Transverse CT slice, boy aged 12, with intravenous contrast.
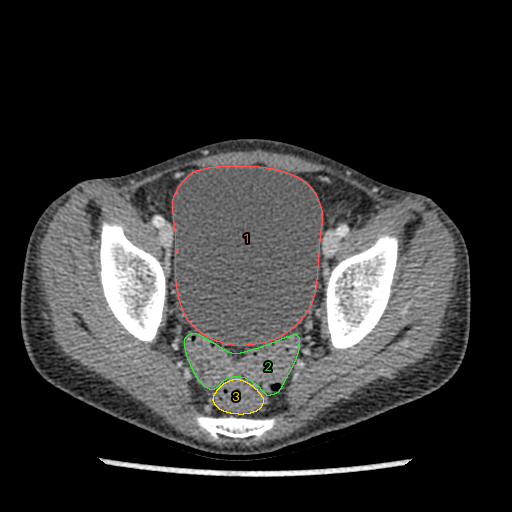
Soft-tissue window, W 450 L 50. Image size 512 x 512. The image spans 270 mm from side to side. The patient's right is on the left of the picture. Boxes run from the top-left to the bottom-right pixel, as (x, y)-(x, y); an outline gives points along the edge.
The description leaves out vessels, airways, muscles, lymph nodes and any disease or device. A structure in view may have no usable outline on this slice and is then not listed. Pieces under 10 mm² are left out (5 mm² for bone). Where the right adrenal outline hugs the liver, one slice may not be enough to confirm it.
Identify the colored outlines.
1: urinary bladder
2: large intestine
3: rectum
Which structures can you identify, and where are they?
Urinary bladder: outline (216, 166) (258, 166) (297, 176) (313, 189) (322, 210) (316, 288) (311, 305) (293, 328) (269, 341) (233, 345) (211, 339) (187, 320) (179, 302) (175, 281) (172, 199) (189, 174); 64.3 cm²
Large intestine: outline (191, 333) (199, 334) (232, 353) (257, 348) (296, 334) (299, 337) (299, 349) (281, 388) (274, 394) (266, 395) (250, 380) (239, 376) (229, 377) (216, 388) (209, 389) (197, 379) (186, 356) (184, 338); 12.4 cm²
Rectum: outline (232, 379) (243, 380) (257, 389) (263, 397) (263, 403) (259, 409) (250, 413) (238, 414) (223, 411) (214, 404) (212, 399) (216, 390) (223, 383); 3.8 cm²
Bones: outline (105, 224) (121, 227) (125, 237) (137, 248) (151, 255) (162, 269) (165, 283) (162, 315) (151, 340) (141, 340) (130, 333) (114, 315) (104, 295) (100, 249); outline (200, 417) (215, 419) (236, 418) (250, 420) (273, 420) (273, 424) (269, 429) (267, 429) (259, 436) (253, 434) (244, 437) (233, 437) (217, 432) (215, 434) (216, 437) (214, 437) (199, 424) (198, 418); outline (385, 236) (394, 238) (397, 243) (396, 264) (386, 306) (377, 323) (357, 343) (337, 348) (331, 341) (327, 321) (329, 279) (342, 261) (369, 249)
Skin surface: outline (235, 139) (274, 140) (311, 150) (384, 184) (424, 196) (451, 219) (463, 238) (468, 255) (470, 325) (463, 358) (443, 385) (416, 401) (361, 423) (272, 453) (255, 457) (222, 457) (164, 439) (103, 413) (63, 392) (38, 372) (22, 336) (20, 296) (30, 236) (48, 206) (81, 182) (128, 174) (202, 146)